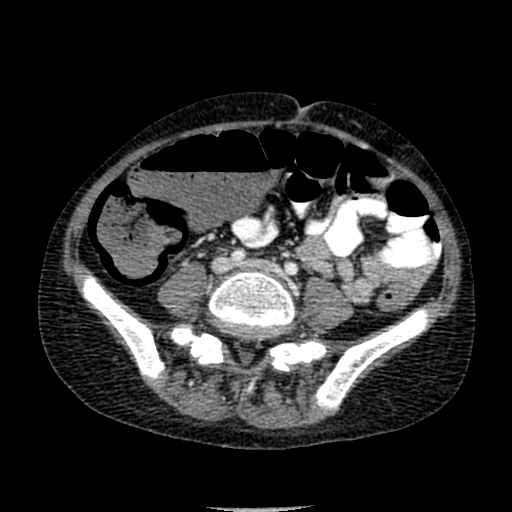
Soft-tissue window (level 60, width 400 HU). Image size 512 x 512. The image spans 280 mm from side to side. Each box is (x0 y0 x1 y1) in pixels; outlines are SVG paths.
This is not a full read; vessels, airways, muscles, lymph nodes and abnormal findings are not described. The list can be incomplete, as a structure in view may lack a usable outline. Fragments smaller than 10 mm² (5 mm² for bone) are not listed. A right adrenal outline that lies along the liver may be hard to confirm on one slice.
Axial CT image, male aged 12, IV and oral contrast given.
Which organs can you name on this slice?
Large intestine and small intestine.
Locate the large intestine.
Outline M254 125L302 126L338 137L342 142L336 170L325 177L311 175L299 167L283 171L266 200L254 212L234 217L205 231L188 233L182 250L167 257L165 269L149 284L128 286L111 277L102 267L86 232L87 219L99 193L139 159L171 140L209 130Z; (377 278 422 312).
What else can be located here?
- Small intestine: outline M347 144L362 146L422 191L440 239L438 260L422 279L403 275L387 278L371 291L369 301L361 306L349 300L336 279L318 275L304 263L297 248L309 229L296 212L286 211L281 216L278 234L263 247L241 244L231 228L234 220L254 216L270 204L279 195L285 174L300 170L320 180L335 176L340 168L343 147Z
- Bones: outline M88 277L93 278L112 300L150 331L158 358L163 364V368L157 374V377L154 378L141 371L132 350L123 336L111 321L85 297L83 288Z; outline M176 328H188L192 335L195 337H200L203 334H209L217 338L221 342L220 350L222 360L217 363H200L198 361V358L193 356L191 353L193 343L192 340L180 344L173 339L172 332Z; outline M245 272L261 273L275 280L288 293L294 311L289 323H272L264 327L251 326L244 322L235 323L223 320L212 313L209 304L214 292L229 278Z; outline M310 341H314L324 346L325 352L318 358H312L308 362L298 361L295 363L287 364L286 365L288 369L286 371L280 370L274 366L273 361L275 358L270 354V350L272 348L284 343L299 346Z; outline M419 310L425 311L427 320L420 332L373 359L355 377L335 407L331 408L318 403L316 395L318 390L348 349L386 332Z
- Skin surface: outline M252 91L280 93L302 102H340L372 114L404 136L423 155L459 213L469 241L473 271L475 325L471 356L465 376L449 401L409 427L363 439L284 450L231 449L184 441L144 431L94 411L63 383L46 356L38 324L40 273L52 228L71 196L109 156L159 118L205 98Z